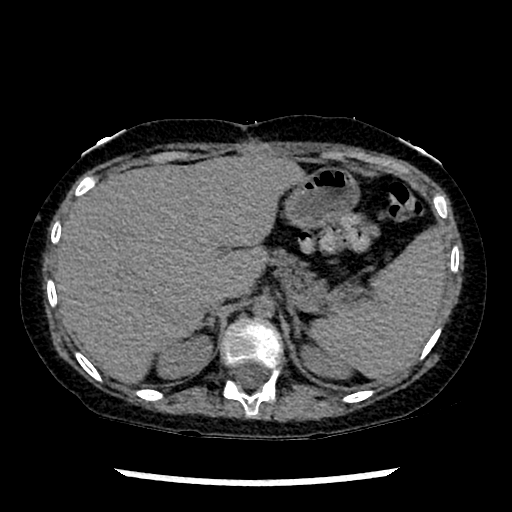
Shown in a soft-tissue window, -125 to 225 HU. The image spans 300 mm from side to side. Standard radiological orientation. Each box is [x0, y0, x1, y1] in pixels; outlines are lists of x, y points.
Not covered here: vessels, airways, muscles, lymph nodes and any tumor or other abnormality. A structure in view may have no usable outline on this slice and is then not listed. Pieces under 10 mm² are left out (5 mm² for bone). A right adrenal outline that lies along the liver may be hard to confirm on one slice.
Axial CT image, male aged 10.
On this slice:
- Liver: outline 233,156 285,158 296,162 305,172 279,196 273,225 261,243 269,253 267,264 245,293 219,303 203,315 189,335 156,353 141,380 126,382 112,376 85,350 60,310 56,264 70,211 92,188 120,173 143,167 188,165
- Right kidney: [156, 335, 212, 379]
- Right adrenal gland: [196, 316, 214, 331]
- Spinal canal: [234, 363, 265, 388]
- Pancreas: outline 274,247 283,248 297,258 309,262 310,268 317,272 319,278 326,279 330,287 335,287 350,278 356,278 364,286 367,294 327,314 315,314 302,310 298,305 296,291 292,284 283,281 280,272 270,264 270,255
- Stomach: outline 330,167 343,169 354,178 360,193 356,205 347,213 322,225 312,228 295,226 285,213 288,196 309,174
- Left adrenal gland: outline 286,306 291,306 297,317 307,325 309,329 309,336 303,330 300,329 300,339 296,340 294,338 294,320 291,314 286,310
- Large intestine: outline 392,181 402,182 414,197 421,200 424,209 420,216 413,215 402,222 388,217 383,218 378,223 380,235 362,252 345,250 327,256 318,250 309,254 301,250 298,235 302,230 315,233 321,227 359,210 366,212 373,219 375,212 388,204 387,189
- Left kidney: outline 303,343 315,346 345,362 355,370 354,375 346,379 331,379 311,372 303,364 298,354 298,349
- Spleen: outline 431,226 439,230 443,242 445,282 433,323 417,351 396,370 370,378 317,344 312,338 310,323 366,298 371,277
- Small intestine: [333, 267, 348, 274]
- Skeleton: [48, 283, 56, 303]; [52, 225, 60, 241]; [76, 178, 93, 194]; [77, 355, 99, 378]; [138, 390, 160, 399]; outline 274,373 276,375 273,396 269,399 262,401 258,405 257,410 254,413 249,413 239,400 231,399 227,397 224,393 226,385 229,382 231,382 239,392 247,396 252,396 262,390 264,385; outline 257,325 270,330 277,341 278,349 273,365 270,366 254,357 242,357 240,359 230,362 227,358 228,353 232,357 237,357 241,355 248,356 253,352 255,347 255,340 251,335 247,333 246,330 250,326; [346, 392, 369, 401]; [423, 332, 438, 354]; [434, 197, 446, 215]; [450, 250, 457, 269]
- Outer skin contour: outline 297,114 352,118 402,138 436,159 461,190 481,236 487,283 479,330 458,370 432,400 412,414 390,423 338,435 285,440 209,437 139,427 92,412 49,371 30,341 22,320 20,273 24,249 34,219 51,190 93,145 138,124 170,118 211,118 251,123